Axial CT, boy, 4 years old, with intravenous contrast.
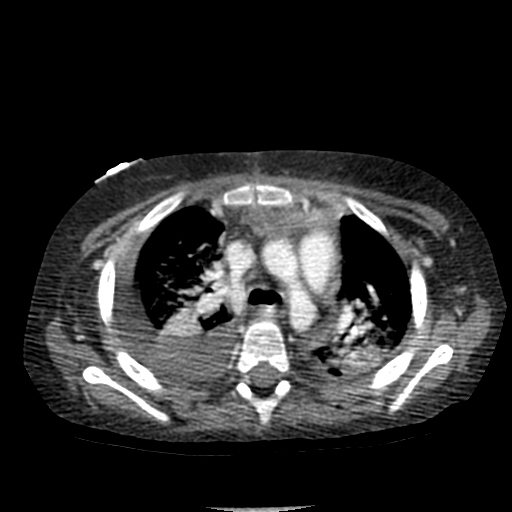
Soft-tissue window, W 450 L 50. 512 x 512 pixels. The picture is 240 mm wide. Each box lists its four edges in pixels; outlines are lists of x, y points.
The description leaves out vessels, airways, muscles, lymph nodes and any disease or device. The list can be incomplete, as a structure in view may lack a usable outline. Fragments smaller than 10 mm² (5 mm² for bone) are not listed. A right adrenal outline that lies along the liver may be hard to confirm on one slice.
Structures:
- Right lung: outline (189, 206) (203, 208) (222, 224) (223, 229) (214, 245) (204, 243) (199, 247) (201, 271) (187, 286) (177, 290) (170, 313) (156, 326) (146, 313) (136, 285) (137, 261) (143, 245) (157, 226) (174, 212); left=203, top=308, right=228, bottom=328
- Vertebral canal: left=251, top=364, right=277, bottom=387
- Esophagus: left=256, top=307, right=286, bottom=317
- Left lung: outline (349, 214) (384, 236) (409, 267) (412, 316) (405, 335) (393, 347) (380, 346) (370, 337) (370, 324) (358, 311) (358, 302) (337, 298) (340, 286) (338, 225) (340, 219)
- Bone: outline (91, 366) (100, 369) (112, 381) (142, 399) (151, 408) (164, 414) (166, 418) (159, 419) (145, 410) (137, 402) (122, 391) (110, 385) (104, 383) (91, 383) (87, 381) (84, 378) (83, 374) (85, 369); left=98, top=262, right=114, bottom=321; outline (122, 352) (126, 353) (132, 359) (146, 368) (150, 372) (159, 387) (157, 389) (148, 389) (140, 385) (129, 376) (118, 361) (118, 357); outline (172, 197) (177, 197) (179, 199) (179, 202) (168, 213) (154, 224) (145, 229) (139, 229) (137, 227) (136, 225) (156, 206); left=224, top=183, right=291, bottom=206; left=237, top=383, right=251, bottom=398; left=238, top=322, right=287, bottom=371; left=255, top=401, right=275, bottom=420; left=276, top=380, right=289, bottom=395; outline (348, 199) (360, 204) (374, 215) (381, 222) (385, 229) (383, 231) (378, 230) (358, 216) (347, 203); outline (409, 351) (411, 351) (412, 355) (405, 370) (390, 383) (378, 389) (373, 387) (372, 385) (377, 373) (391, 360); outline (443, 344) (446, 344) (452, 349) (451, 357) (445, 363) (437, 364) (428, 370) (417, 381) (408, 394) (408, 396) (397, 408) (393, 409) (391, 407) (404, 391) (410, 381) (424, 366) (435, 350); left=411, top=270, right=428, bottom=337
- Body surface (skin): outline (280, 149) (349, 151) (398, 160) (443, 182) (469, 208) (489, 244) (505, 301) (493, 349) (471, 391) (457, 403) (420, 423) (321, 440) (168, 443) (85, 427) (58, 414) (46, 401) (28, 370) (23, 342) (42, 257) (52, 233) (71, 206) (103, 174) (125, 162) (181, 153)